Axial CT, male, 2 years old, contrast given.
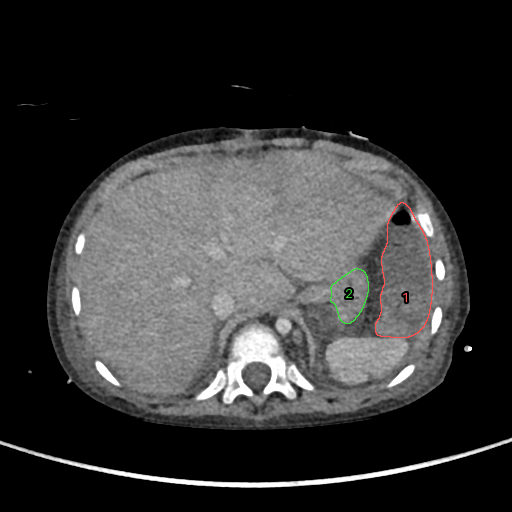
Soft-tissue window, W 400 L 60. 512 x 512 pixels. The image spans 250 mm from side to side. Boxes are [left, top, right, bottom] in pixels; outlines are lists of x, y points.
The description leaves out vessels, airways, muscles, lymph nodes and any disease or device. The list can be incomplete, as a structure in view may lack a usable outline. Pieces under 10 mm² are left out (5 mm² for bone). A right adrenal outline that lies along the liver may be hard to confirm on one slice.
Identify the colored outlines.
1: large bowel
2: stomach
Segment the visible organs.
- Liver: outline 281,153 301,155 328,164 392,200 393,206 384,223 352,266 331,280 296,283 295,293 285,300 244,310 236,305 229,291 218,289 211,299 215,317 211,345 190,383 173,397 149,395 129,388 89,350 80,326 82,299 76,267 95,214 115,192 150,174 232,157 260,161
- Vertebral canal: [243, 363, 269, 389]
- Esophagus: [298, 285, 329, 304]
- Spleen: outline 342,337 398,338 406,342 406,350 399,362 387,373 366,381 345,383 332,374 326,358 328,344 332,340
- Stomach: [330, 268, 368, 323]
- Large bowel: outline 400,202 410,208 427,240 432,275 431,303 427,320 417,333 408,337 380,336 375,332 375,323 381,311 380,294 384,284 381,256 387,242 388,220
- Bone: [72, 288, 79, 313]; [76, 235, 83, 252]; [96, 362, 117, 384]; [198, 371, 225, 399]; outline 252,330 260,330 269,334 275,341 275,349 270,355 273,358 278,356 284,362 284,380 294,390 295,396 293,398 287,397 278,390 265,393 264,389 271,378 271,368 263,361 249,361 241,369 241,378 251,391 251,394 240,393 229,402 225,401 224,394 228,386 228,367 232,362 236,362 239,359 234,353 235,344 241,336; [287, 366, 311, 389]; [390, 366, 413, 385]; [418, 214, 432, 235]; [432, 308, 441, 332]; [436, 261, 444, 279]
- Body surface (skin): outline 214,126 313,128 355,134 394,154 429,187 445,209 459,240 467,273 469,306 462,329 453,342 449,367 428,393 390,413 350,423 291,429 204,429 152,423 125,415 99,403 72,382 54,350 46,314 50,261 66,215 86,187 131,150 163,136